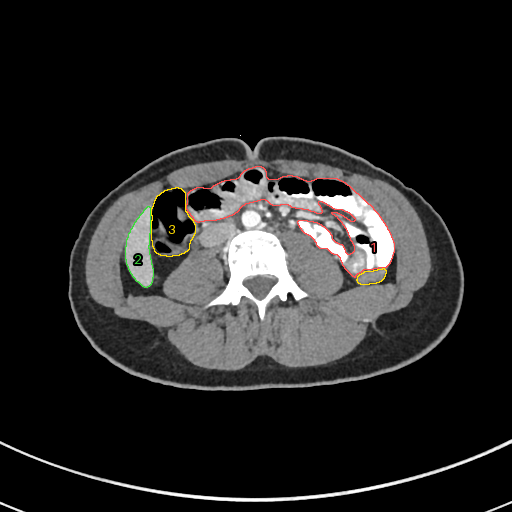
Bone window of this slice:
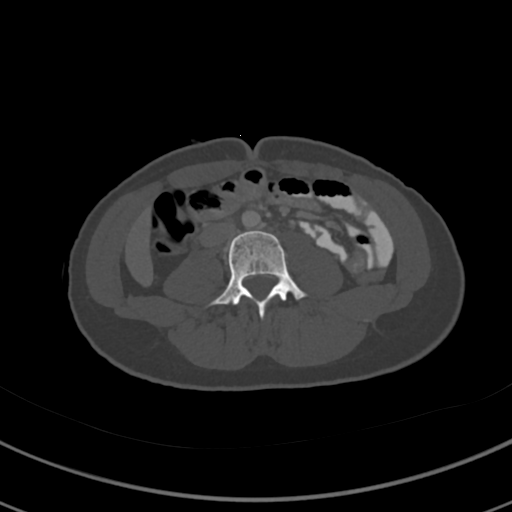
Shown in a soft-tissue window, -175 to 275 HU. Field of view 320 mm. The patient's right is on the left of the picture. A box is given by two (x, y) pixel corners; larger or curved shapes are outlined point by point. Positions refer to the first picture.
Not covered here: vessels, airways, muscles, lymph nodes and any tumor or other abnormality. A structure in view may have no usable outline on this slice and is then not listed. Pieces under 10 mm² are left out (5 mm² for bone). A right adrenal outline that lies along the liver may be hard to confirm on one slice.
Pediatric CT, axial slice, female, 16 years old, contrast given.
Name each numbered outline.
1: small intestine
2: liver
3: large intestine
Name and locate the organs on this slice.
Liver: (125, 206)-(153, 287)
Small intestine: outline (255, 166) (263, 167) (269, 179) (292, 175) (307, 181) (337, 178) (345, 182) (373, 207) (387, 226) (394, 242) (390, 263) (386, 267) (364, 269) (354, 277) (336, 254) (319, 248) (301, 230) (298, 220) (321, 224) (348, 254) (354, 250) (346, 229) (331, 212) (351, 221) (355, 219) (348, 212) (334, 209) (321, 201) (318, 202) (321, 213) (287, 204) (272, 205) (261, 199) (246, 203) (224, 218) (199, 222) (193, 219) (186, 209) (190, 190) (210, 188) (221, 181) (235, 179) (244, 170)
Large intestine: (151, 187)-(195, 256); (356, 268)-(386, 284)
Skeleton: outline (253, 231) (268, 232) (278, 239) (286, 254) (288, 273) (306, 294) (296, 299) (289, 291) (284, 300) (275, 295) (265, 305) (262, 319) (257, 304) (244, 295) (240, 297) (237, 304) (231, 302) (209, 304) (224, 291) (230, 280) (228, 261) (232, 241) (244, 232) with a hole (256, 274) (271, 274) (278, 278) (278, 282) (262, 300) (257, 300) (242, 285) (244, 278)
Outer skin contour: outline (275, 136) (315, 140) (355, 154) (412, 189) (439, 215) (453, 239) (463, 269) (461, 307) (449, 332) (428, 353) (399, 369) (365, 379) (308, 387) (238, 391) (188, 389) (143, 379) (110, 362) (92, 346) (79, 328) (68, 294) (70, 255) (89, 214) (127, 178) (169, 152) (214, 139) (230, 138) (254, 143)